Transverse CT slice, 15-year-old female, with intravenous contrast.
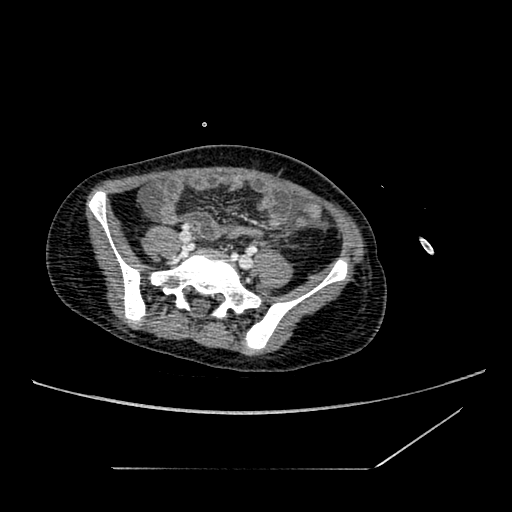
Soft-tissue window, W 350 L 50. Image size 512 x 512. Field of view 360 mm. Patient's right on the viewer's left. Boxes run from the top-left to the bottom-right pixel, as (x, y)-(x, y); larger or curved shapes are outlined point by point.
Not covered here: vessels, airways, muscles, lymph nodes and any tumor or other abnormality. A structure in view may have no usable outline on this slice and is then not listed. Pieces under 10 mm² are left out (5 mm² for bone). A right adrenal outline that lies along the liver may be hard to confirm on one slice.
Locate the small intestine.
Outline (204, 172) (255, 174) (267, 178) (283, 186) (297, 198) (318, 203) (322, 209) (321, 216) (297, 228) (295, 222) (303, 212) (295, 208) (283, 223) (271, 226) (267, 222) (266, 212) (255, 207) (256, 202) (265, 194) (253, 190) (249, 184) (229, 191) (230, 186) (222, 183) (204, 190) (185, 184) (177, 198) (177, 213) (205, 212) (220, 225) (247, 226) (256, 228) (263, 234) (244, 234) (235, 238) (222, 236) (214, 241) (201, 237) (186, 221) (162, 223) (161, 197) (152, 184) (153, 180) (164, 180) (174, 174) (193, 175).
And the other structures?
- Bones: outline (100, 191) (105, 194) (105, 223) (107, 225) (109, 236) (114, 247) (122, 260) (127, 265) (137, 270) (139, 273) (139, 293) (144, 304) (145, 311) (144, 314) (137, 320) (131, 319) (125, 314) (124, 280) (120, 263) (102, 224) (94, 215) (89, 206) (93, 196); outline (195, 255) (228, 264) (238, 276) (240, 284) (257, 296) (260, 300) (259, 304) (256, 307) (247, 307) (239, 313) (229, 307) (223, 316) (218, 317) (213, 314) (225, 301) (225, 296) (219, 291) (212, 294) (204, 293) (188, 284) (181, 291) (189, 308) (178, 307) (176, 295) (174, 293) (166, 294) (161, 285) (152, 283) (151, 276) (155, 272) (172, 270); outline (338, 260) (342, 260) (346, 264) (346, 275) (343, 279) (326, 284) (292, 306) (281, 317) (263, 347) (252, 348) (247, 344) (247, 333) (255, 324) (264, 318) (271, 306) (280, 302) (290, 302) (296, 300) (311, 291) (328, 276)
- Skin surface: outline (214, 144) (261, 148) (295, 158) (328, 178) (364, 215) (373, 233) (385, 277) (386, 299) (377, 332) (359, 351) (337, 361) (294, 371) (248, 373) (218, 369) (125, 341) (73, 311) (58, 296) (48, 275) (46, 244) (54, 216) (74, 188) (109, 168)